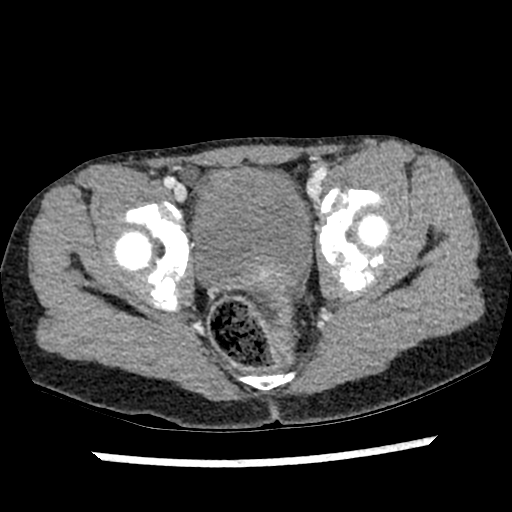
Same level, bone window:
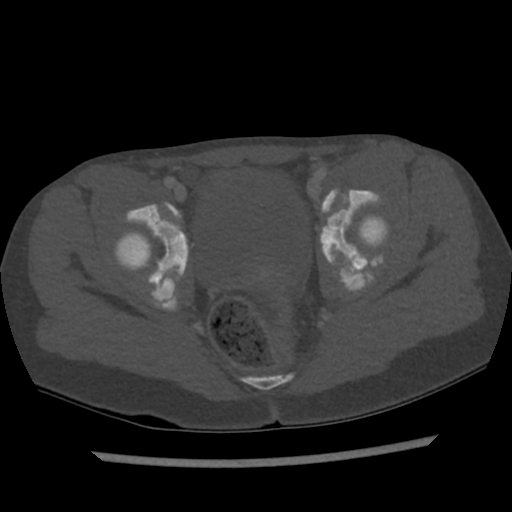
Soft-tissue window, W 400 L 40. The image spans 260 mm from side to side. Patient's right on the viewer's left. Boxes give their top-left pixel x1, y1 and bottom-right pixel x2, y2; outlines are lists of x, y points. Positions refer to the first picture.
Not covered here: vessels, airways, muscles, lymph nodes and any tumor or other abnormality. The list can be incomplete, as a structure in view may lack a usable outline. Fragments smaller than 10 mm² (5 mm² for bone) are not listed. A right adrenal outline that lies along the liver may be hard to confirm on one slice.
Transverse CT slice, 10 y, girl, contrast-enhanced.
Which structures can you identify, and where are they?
- Head of the right femur: outline [132, 232, 138, 232, 143, 234, 148, 239, 151, 248, 147, 264, 141, 269, 133, 271, 122, 267, 117, 262, 114, 256, 114, 246, 119, 238, 125, 233]
- Small bowel: outline [241, 167, 258, 167, 267, 170, 253, 198, 241, 209, 200, 235, 194, 236, 192, 226, 195, 196, 204, 174, 208, 170]
- Bladder: outline [273, 172, 282, 174, 292, 183, 307, 212, 310, 257, 306, 276, 299, 279, 276, 267, 258, 264, 224, 284, 200, 285, 193, 256, 196, 241, 246, 208]
- Rectum: outline [272, 294, 282, 294, 291, 305, 295, 332, 293, 364, 277, 372, 238, 370, 219, 355, 210, 343, 206, 331, 208, 310, 214, 302, 227, 295, 260, 298]
- Uterus with cervix: outline [258, 266, 265, 266, 277, 270, 293, 278, 297, 283, 294, 288, 289, 291, 259, 291, 241, 289, 233, 287, 230, 284, 231, 281, 251, 272]
- Large bowel: x1=293 y1=164 x2=304 y2=177
- Head of the left femur: outline [368, 213, 376, 213, 385, 217, 390, 227, 389, 235, 380, 244, 375, 246, 370, 246, 363, 243, 359, 239, 357, 234, 357, 226, 360, 219, 365, 214]
- Remaining bones: outline [149, 204, 157, 205, 162, 218, 164, 217, 179, 225, 187, 239, 188, 259, 186, 267, 183, 274, 174, 283, 174, 295, 177, 302, 174, 309, 166, 309, 154, 303, 155, 300, 151, 291, 155, 286, 148, 282, 148, 276, 157, 267, 156, 261, 160, 260, 166, 252, 163, 242, 155, 237, 144, 223, 126, 220, 126, 214, 129, 210]; x1=164 y1=202 x2=181 y2=219; outline [290, 373, 293, 374, 293, 377, 290, 380, 269, 389, 260, 389, 240, 379, 247, 376, 261, 377, 279, 374, 285, 376]; outline [350, 189, 370, 190, 376, 193, 380, 199, 374, 204, 362, 205, 355, 211, 351, 223, 344, 232, 345, 240, 355, 245, 362, 254, 367, 255, 369, 261, 380, 254, 383, 259, 381, 263, 375, 266, 367, 264, 361, 271, 363, 273, 365, 271, 370, 272, 373, 279, 361, 289, 355, 291, 348, 290, 340, 281, 340, 268, 345, 265, 343, 254, 339, 251, 335, 263, 331, 264, 325, 258, 319, 240, 321, 229, 327, 223, 327, 218, 341, 207, 346, 208, 348, 206, 347, 202, 342, 202, 341, 194, 346, 195]; x1=321 y1=188 x2=338 y2=212
- Body surface (skin): outline [359, 134, 402, 138, 453, 159, 475, 182, 510, 240, 510, 300, 491, 353, 478, 370, 419, 399, 372, 415, 324, 425, 272, 425, 235, 432, 191, 431, 151, 417, 109, 411, 56, 393, 33, 378, 19, 351, 1, 300, 0, 263, 1, 251, 19, 216, 45, 187, 88, 160, 118, 152, 228, 138, 311, 138]